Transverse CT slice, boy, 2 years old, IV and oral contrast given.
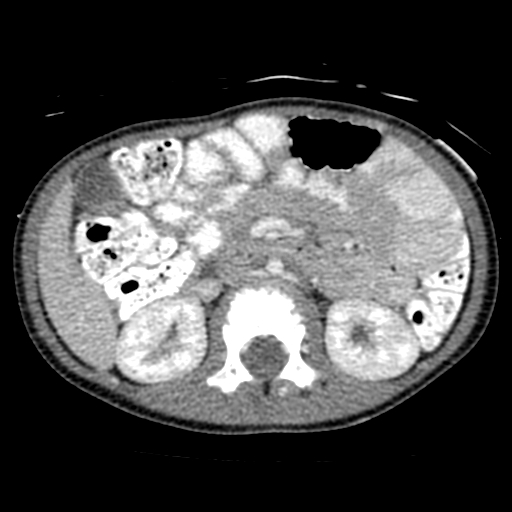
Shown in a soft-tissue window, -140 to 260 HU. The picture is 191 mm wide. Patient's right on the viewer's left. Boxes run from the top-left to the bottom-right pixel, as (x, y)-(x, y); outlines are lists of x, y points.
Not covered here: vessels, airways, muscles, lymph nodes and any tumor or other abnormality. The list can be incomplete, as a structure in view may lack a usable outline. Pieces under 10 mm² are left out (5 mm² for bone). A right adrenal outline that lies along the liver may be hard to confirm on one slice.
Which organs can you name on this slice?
Liver, large intestine, gallbladder, right kidney, small intestine, duodenum, spinal canal and left kidney.
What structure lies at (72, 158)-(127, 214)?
Gallbladder.
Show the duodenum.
Outline (281, 240) (309, 240) (316, 244) (316, 248) (306, 259) (298, 263) (269, 256) (262, 263) (236, 267) (225, 276) (219, 290) (208, 301) (203, 301) (196, 295) (184, 292) (186, 282) (199, 263) (215, 250) (233, 244).
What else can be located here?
Liver: outline (69, 181) (72, 181) (69, 252) (101, 291) (117, 332) (113, 363) (106, 370) (90, 366) (64, 342) (46, 311) (40, 290) (37, 250) (42, 223) (52, 200)
Large intestine: outline (156, 137) (180, 138) (183, 160) (168, 194) (144, 210) (160, 234) (182, 242) (195, 255) (197, 262) (178, 293) (145, 304) (118, 325) (102, 286) (85, 272) (71, 251) (71, 225) (79, 211) (113, 217) (128, 207) (130, 196) (107, 157) (122, 146); outline (298, 113) (364, 122) (377, 127) (383, 133) (383, 141) (365, 163) (349, 172) (309, 170) (295, 162) (286, 148) (286, 119) (289, 115); outline (457, 205) (463, 215) (470, 248) (467, 285) (448, 332) (435, 349) (424, 352) (414, 328) (404, 314) (404, 309) (419, 289) (422, 278) (452, 256) (460, 246) (462, 230) (449, 217)
Right kidney: outline (177, 295) (196, 297) (201, 303) (207, 336) (207, 349) (202, 360) (194, 369) (171, 381) (141, 383) (130, 379) (116, 363) (116, 347) (123, 327) (146, 306)
Small intestine: outline (249, 111) (276, 114) (283, 118) (285, 152) (295, 165) (306, 172) (353, 174) (376, 155) (385, 137) (390, 135) (410, 147) (444, 180) (456, 200) (447, 218) (461, 231) (461, 238) (451, 254) (419, 279) (401, 310) (352, 294) (341, 295) (331, 301) (312, 287) (298, 267) (318, 250) (319, 244) (311, 230) (291, 217) (278, 214) (262, 217) (253, 222) (241, 237) (201, 257) (179, 237) (162, 233) (157, 228) (147, 209) (163, 202) (174, 189) (183, 168) (185, 141) (229, 126) (238, 116)
Spinal canal: (241, 335)-(288, 378)
Left kidney: outline (348, 296) (386, 306) (410, 326) (417, 339) (419, 354) (406, 371) (388, 379) (361, 380) (344, 373) (331, 362) (325, 346) (326, 315) (335, 300)
Skeleton: outline (268, 286) (290, 298) (294, 305) (291, 313) (297, 313) (302, 318) (299, 323) (304, 326) (305, 333) (300, 342) (299, 355) (316, 376) (310, 385) (303, 387) (279, 377) (290, 355) (284, 344) (269, 333) (255, 335) (239, 352) (239, 359) (252, 379) (240, 382) (230, 392) (223, 391) (217, 385) (209, 385) (207, 379) (225, 363) (227, 347) (222, 328) (228, 323) (230, 303) (236, 293) (244, 288) (258, 290)
Outer skin contour: outline (272, 96) (325, 99) (384, 111) (438, 137) (463, 157) (483, 192) (495, 230) (498, 253) (495, 304) (479, 340) (453, 367) (399, 405) (363, 423) (319, 432) (221, 435) (177, 429) (121, 411) (68, 382) (46, 362) (33, 344) (16, 297) (14, 236) (22, 208) (35, 185) (70, 151) (121, 126) (198, 114)